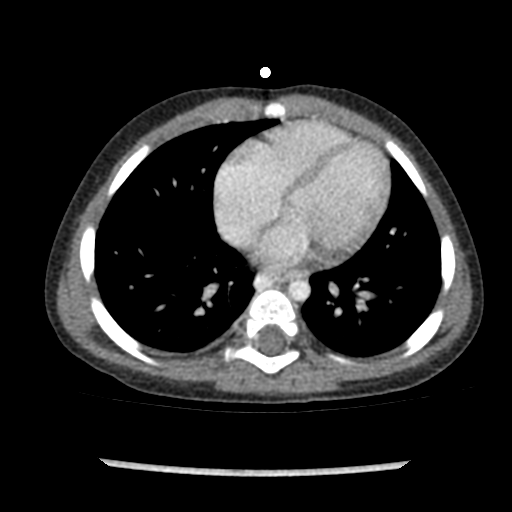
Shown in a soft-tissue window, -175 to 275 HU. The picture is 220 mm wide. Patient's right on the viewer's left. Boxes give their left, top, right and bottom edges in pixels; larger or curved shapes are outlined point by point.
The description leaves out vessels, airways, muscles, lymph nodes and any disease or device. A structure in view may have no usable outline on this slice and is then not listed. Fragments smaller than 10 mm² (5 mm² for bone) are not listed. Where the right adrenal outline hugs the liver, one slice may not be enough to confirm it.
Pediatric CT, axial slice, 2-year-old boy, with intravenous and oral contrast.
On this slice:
[{"structure": "right lung", "location": ["outline (258, 120) (272, 120) (274, 123) (236, 144) (217, 167) (211, 186) (215, 232) (243, 260) (240, 266) (233, 268) (250, 276) (247, 281) (252, 292) (246, 305) (220, 333) (205, 337) (191, 349) (151, 344) (138, 339) (109, 311) (96, 278) (96, 236) (110, 203) (130, 175) (153, 152) (171, 140) (208, 126) with a hole (214, 279) (221, 283) (213, 299) (215, 306) (202, 318) (194, 318) (191, 312) (201, 287)"]},
{"structure": "heart", "location": ["outline (303, 119) (333, 122) (368, 139) (381, 150) (389, 169) (387, 202) (372, 231) (348, 256) (322, 269) (270, 264) (252, 258) (223, 238) (214, 214) (216, 177) (233, 151) (257, 134)"]},
{"structure": "spinal canal", "location": ["left=259, top=325, right=284, bottom=354"]},
{"structure": "esophagus", "location": ["left=270, top=270, right=307, bottom=282"]},
{"structure": "left lung", "location": ["outline (394, 162) (421, 196) (435, 227) (439, 241) (439, 288) (423, 320) (396, 345) (362, 355) (341, 351) (327, 344) (312, 330) (302, 309) (312, 295) (312, 277) (350, 260) (375, 232) (390, 204) with a hole (360, 273) (372, 278) (366, 287) (393, 300) (392, 304) (385, 298) (370, 302) (371, 309) (361, 315) (361, 326) (357, 324) (349, 291) with a hole (328, 278) (334, 279) (342, 290) (340, 304) (344, 313) (336, 320) (330, 315) (332, 309) (325, 305) (328, 295) (325, 281)"]},
{"structure": "bones", "location": ["left=80, top=227, right=94, bottom=279", "outline (93, 299) (97, 300) (118, 326) (136, 342) (138, 346) (137, 350) (141, 354) (150, 359) (153, 363) (147, 362) (131, 354) (118, 345) (104, 331) (92, 310) (91, 305)", "outline (144, 146) (147, 146) (148, 148) (146, 154) (119, 186) (112, 193) (109, 193) (110, 186) (120, 168) (130, 157)", "outline (248, 345) (257, 352) (267, 357) (280, 356) (291, 351) (297, 352) (298, 355) (295, 359) (286, 365) (270, 373) (264, 371) (255, 364) (240, 357) (230, 356) (226, 358) (226, 351) (228, 349) (232, 352) (235, 352)", "left=247, top=289, right=297, bottom=337", "left=266, top=104, right=284, bottom=115", "outline (389, 141) (396, 145) (403, 152) (415, 168) (424, 185) (424, 194) (386, 146) (387, 142)", "outline (438, 311) (441, 311) (442, 317) (433, 335) (419, 349) (408, 355) (405, 355) (410, 348) (407, 343) (410, 337) (430, 315)", "left=441, top=236, right=455, bottom=289"]},
{"structure": "skin surface", "location": ["outline (257, 84) (320, 85) (361, 95) (404, 122) (443, 173) (465, 218) (477, 253) (483, 303) (479, 324) (468, 345) (446, 368) (423, 383) (385, 395) (304, 404) (247, 405) (171, 399) (137, 391) (92, 367) (73, 354) (54, 331) (45, 304) (45, 276) (50, 251) (78, 185) (106, 143) (132, 118) (172, 96) (204, 88)"]}]